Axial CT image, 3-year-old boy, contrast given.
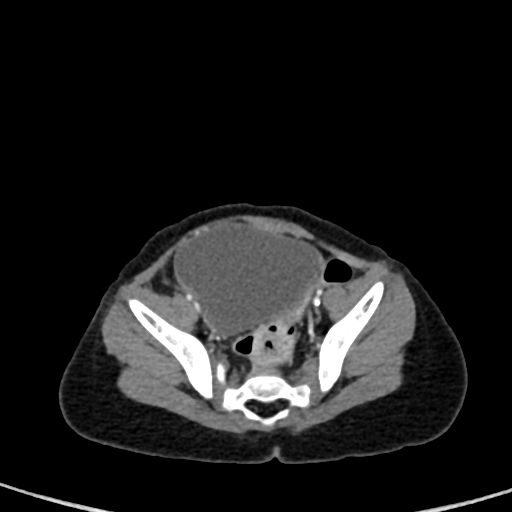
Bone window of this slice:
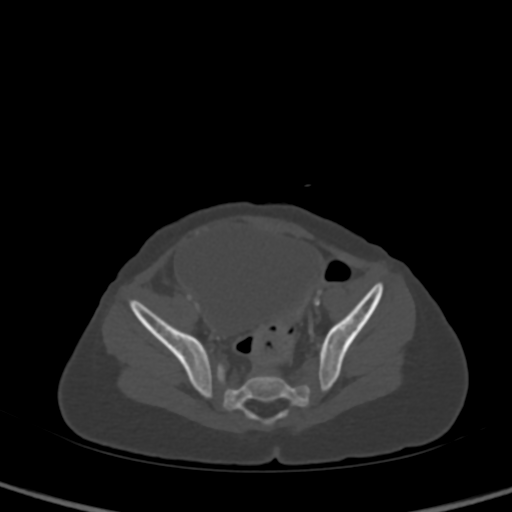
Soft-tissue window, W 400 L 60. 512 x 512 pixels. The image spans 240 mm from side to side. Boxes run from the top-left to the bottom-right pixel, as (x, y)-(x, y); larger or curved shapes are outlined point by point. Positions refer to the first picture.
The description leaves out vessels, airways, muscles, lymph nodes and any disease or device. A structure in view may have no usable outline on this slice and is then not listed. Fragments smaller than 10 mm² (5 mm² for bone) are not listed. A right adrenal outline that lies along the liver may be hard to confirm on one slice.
Anatomy:
[{"structure": "urinary bladder", "location": ["outline (225, 223) (241, 223) (298, 240) (320, 254) (322, 264) (318, 279) (299, 307) (286, 315) (267, 319) (232, 334) (219, 333) (208, 324) (199, 299) (178, 280) (174, 258) (188, 238)"]},
{"structure": "rectum", "location": ["(231, 320)-(297, 368)"]},
{"structure": "large intestine", "location": ["(285, 305)-(305, 321)", "(321, 256)-(354, 287)"]},
{"structure": "bones", "location": ["outline (133, 299) (142, 303) (170, 325) (193, 336) (200, 342) (209, 360) (211, 371) (210, 397) (204, 396) (193, 386) (177, 358) (142, 325) (130, 307) (129, 301)", "(217, 365)-(223, 381)", "outline (257, 376) (275, 376) (283, 380) (292, 388) (306, 385) (309, 388) (307, 404) (304, 406) (295, 405) (286, 397) (276, 397) (270, 400) (262, 400) (255, 397) (248, 398) (242, 405) (259, 419) (249, 418) (241, 409) (228, 409) (223, 405) (224, 393) (227, 389) (238, 389) (250, 378)", "(262, 410)-(287, 424)", "outline (378, 282) (383, 285) (383, 291) (374, 312) (348, 348) (343, 358) (339, 375) (331, 386) (323, 391) (320, 387) (318, 375) (319, 354) (327, 333)"]},
{"structure": "skin surface", "location": ["outline (228, 203) (281, 204) (306, 210) (373, 244) (413, 274) (451, 327) (465, 359) (465, 396) (455, 419) (442, 434) (414, 447) (370, 457) (309, 464) (226, 465) (115, 449) (84, 438) (68, 424) (59, 402) (60, 381) (115, 277) (160, 229) (199, 210)"]}]